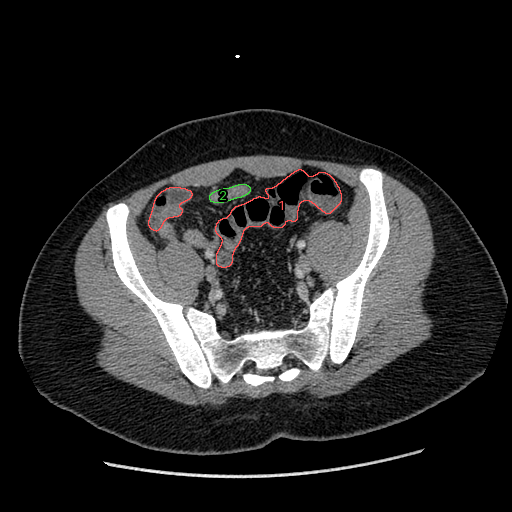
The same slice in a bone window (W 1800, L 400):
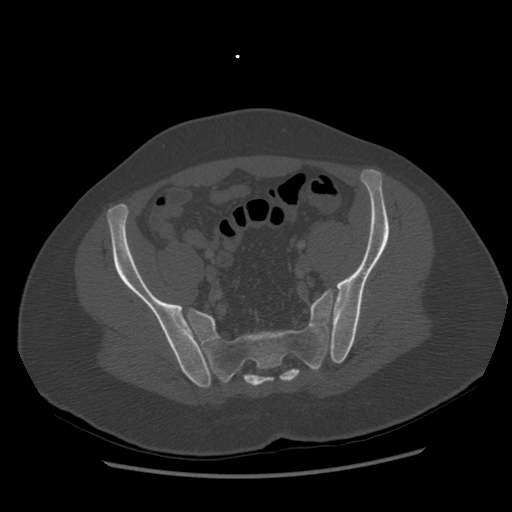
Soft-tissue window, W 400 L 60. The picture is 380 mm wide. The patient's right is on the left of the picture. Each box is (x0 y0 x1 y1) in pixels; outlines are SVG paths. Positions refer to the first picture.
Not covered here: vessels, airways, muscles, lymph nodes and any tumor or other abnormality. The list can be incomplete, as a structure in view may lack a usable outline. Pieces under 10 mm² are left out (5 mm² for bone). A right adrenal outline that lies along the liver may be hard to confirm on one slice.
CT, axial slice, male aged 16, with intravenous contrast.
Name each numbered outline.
1: large intestine
2: small intestine
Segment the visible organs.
| Label | Position |
|---|---|
| Large intestine | outline M169 187L185 188L190 190L192 195L189 199L182 202L179 205L182 209L181 214L178 216L167 218L163 222L161 227L156 231L151 229L148 225V220L152 210L153 203L156 196L161 191Z; outline M298 169L309 176L318 172L329 174L339 187L340 203L330 213H325L310 201L304 200L299 204L295 221L288 220L282 227H273L267 222L261 226L247 227L233 252L231 264L226 267L218 266L216 253L222 241L215 231L218 220L225 218L235 206L258 196L267 198L266 188L275 186Z |
| Small intestine | (209 184 250 202) |
| Skeleton | outline M366 169L381 174L390 227L388 242L366 280L354 342L345 358L339 363L333 361L328 348L317 370L292 353L285 354L278 365L265 368L258 367L253 359L247 358L226 382L210 369L209 386L201 387L194 383L181 370L153 312L116 271L106 216L108 210L125 204L128 210L126 237L144 283L158 299L179 304L188 325L187 313L192 308L210 315L215 322V331L224 339L228 336L233 340L261 332H297L308 326L310 306L329 289L334 301L338 292L336 284L353 273L363 258L370 223L369 194L360 179Z; (243 374 273 385); (279 368 299 380) |
| Outer skin contour | outline M246 109H273L297 114L390 150L423 171L456 203L488 251L507 295L491 354L482 372L469 385L418 415L377 431L326 441L277 439L259 449L226 455H177L133 445L54 405L40 392L20 354L18 318L28 276L46 240L94 185L156 135L183 122Z |